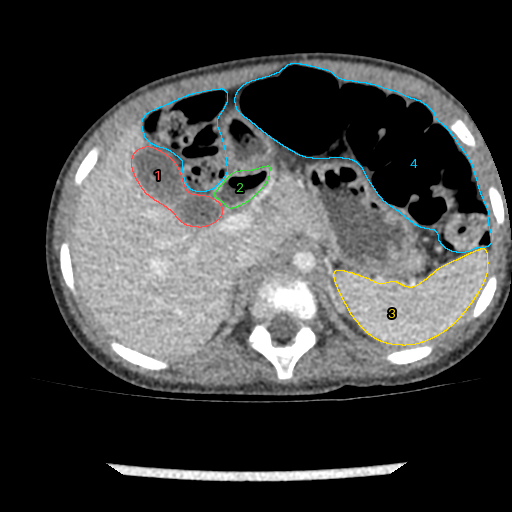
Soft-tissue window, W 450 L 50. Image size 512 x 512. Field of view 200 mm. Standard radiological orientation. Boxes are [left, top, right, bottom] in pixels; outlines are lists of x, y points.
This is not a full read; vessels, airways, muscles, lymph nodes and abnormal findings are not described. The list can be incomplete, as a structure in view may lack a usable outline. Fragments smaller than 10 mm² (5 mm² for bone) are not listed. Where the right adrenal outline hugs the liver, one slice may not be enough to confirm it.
Axial CT, girl aged 4, contrast-enhanced.
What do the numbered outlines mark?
1: gallbladder
2: duodenum
3: spleen
4: large intestine
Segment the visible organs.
- Spinal canal: [271, 313, 297, 337]
- Liver: outline 135,124 139,127 143,143 129,157 133,179 148,198 166,209 181,225 191,229 236,231 265,215 290,234 263,259 233,275 217,328 203,346 186,355 150,355 117,340 90,309 76,268 74,228 83,191 107,151; [279, 170, 292, 179]
- Gallbladder: outline 145,146 160,150 175,162 185,188 190,193 209,196 218,201 222,207 219,219 201,227 186,225 169,209 146,194 136,180 131,167 133,153
- Spleen: outline 480,248 487,252 487,273 472,302 446,330 415,344 386,343 368,334 350,314 333,277 335,270 344,270 378,283 396,281 411,287 439,267
- Stomach: [223, 112, 274, 168]; outline 322,161 342,161 357,167 374,195 408,222 413,245 405,265 394,271 373,272 355,267 337,256 306,180 307,167
- Pancreas: [270, 181, 325, 241]; [398, 250, 424, 274]
- Duodenum: outline 267,165 270,167 270,170 266,183 251,199 245,203 229,208 214,196 214,192 231,173 240,170 251,170
- Large intestine: outline 220,88 227,92 227,102 217,119 225,149 227,172 214,188 195,191 184,181 182,161 169,150 150,143 144,137 141,121 149,111 178,98; outline 290,63 326,69 339,78 375,84 426,104 450,131 472,164 489,214 491,243 465,252 445,248 433,229 414,224 383,201 355,161 299,155 239,113 234,97 243,84 278,72
- Right adrenal gland: [224, 287, 234, 319]
- Left adrenal gland: [326, 278, 345, 313]
- Skeleton: [60, 246, 73, 285]; [76, 150, 97, 181]; [113, 344, 163, 369]; outline 258,326 263,327 267,331 271,343 280,348 291,345 294,342 296,335 302,328 308,328 313,333 313,344 297,360 289,377 284,379 281,378 278,375 274,365 253,346 250,338 253,331; [261, 281, 315, 319]; [389, 346, 429, 363]; [453, 121, 473, 145]; [474, 279, 495, 315]; [490, 189, 503, 221]
- Outer skin contour: outline 326,54 365,56 416,70 445,89 473,123 510,203 510,207 506,207 511,239 507,297 510,301 493,326 477,346 452,367 429,379 400,386 355,388 301,396 191,395 145,389 107,371 83,349 66,325 47,270 46,226 50,202 60,171 74,146 112,106 155,80 231,60